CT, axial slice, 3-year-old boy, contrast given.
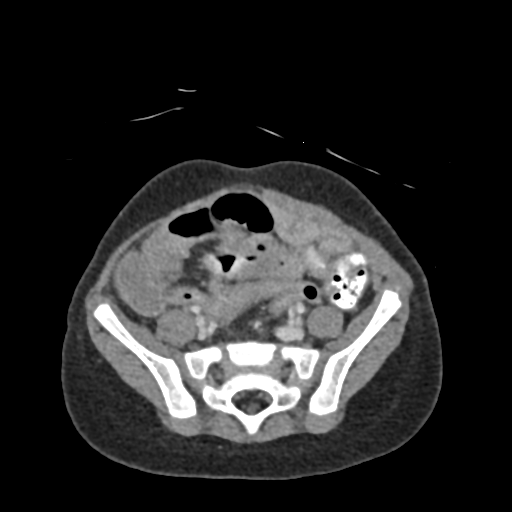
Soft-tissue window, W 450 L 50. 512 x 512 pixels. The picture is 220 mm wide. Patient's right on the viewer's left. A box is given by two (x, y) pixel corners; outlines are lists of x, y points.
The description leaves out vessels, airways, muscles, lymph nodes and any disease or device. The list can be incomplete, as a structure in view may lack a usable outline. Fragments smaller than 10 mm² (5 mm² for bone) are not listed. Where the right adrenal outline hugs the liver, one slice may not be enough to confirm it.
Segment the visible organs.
| Structure | Location |
|---|---|
| Small intestine | outline (237, 188) (253, 190) (288, 209) (344, 230) (361, 246) (370, 262) (365, 265) (352, 263) (322, 253) (310, 243) (299, 251) (304, 273) (295, 283) (271, 297) (258, 300) (227, 324) (212, 318) (196, 303) (169, 305) (155, 317) (142, 315) (130, 308) (116, 291) (112, 277) (114, 268) (126, 252) (164, 220) (217, 194) |
| Large intestine | outline (309, 245) (313, 245) (318, 253) (325, 256) (366, 267) (370, 274) (369, 285) (350, 310) (337, 307) (327, 301) (310, 304) (294, 300) (283, 312) (272, 317) (268, 313) (270, 301) (288, 290) (305, 275) (306, 267) (301, 251) |
| Bones | outline (101, 304) (109, 306) (119, 322) (139, 344) (150, 352) (171, 359) (174, 362) (179, 371) (182, 385) (194, 401) (194, 415) (179, 418) (170, 413) (160, 386) (149, 368) (94, 315) (95, 310); outline (247, 342) (316, 350) (319, 354) (311, 375) (306, 379) (298, 375) (296, 365) (289, 357) (277, 367) (273, 379) (286, 388) (297, 387) (300, 395) (291, 407) (268, 414) (253, 433) (233, 413) (212, 407) (203, 397) (204, 386) (219, 390) (228, 381) (220, 362) (212, 361) (205, 375) (198, 379) (192, 376) (185, 360) (187, 353) (218, 348) (223, 344) with a hole (252, 387) (267, 391) (273, 401) (266, 409) (249, 416) (238, 410) (230, 399) (237, 391); outline (385, 290) (390, 290) (397, 294) (400, 301) (399, 307) (359, 351) (350, 364) (341, 385) (336, 408) (321, 415) (313, 413) (310, 411) (310, 399) (321, 383) (324, 368) (329, 358) (349, 346) (363, 332) (373, 317) |
| Skin surface | outline (195, 159) (239, 166) (301, 161) (330, 168) (353, 182) (407, 245) (421, 266) (429, 287) (441, 341) (442, 379) (431, 413) (405, 443) (376, 458) (320, 475) (281, 480) (212, 479) (166, 476) (128, 467) (98, 452) (78, 432) (69, 416) (61, 384) (62, 346) (74, 290) (101, 237) (127, 201) (162, 170) |